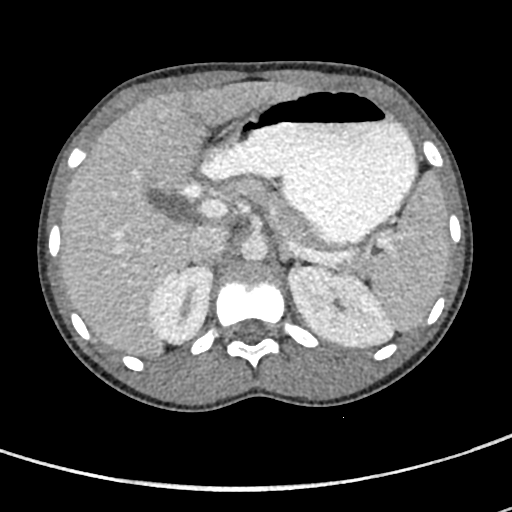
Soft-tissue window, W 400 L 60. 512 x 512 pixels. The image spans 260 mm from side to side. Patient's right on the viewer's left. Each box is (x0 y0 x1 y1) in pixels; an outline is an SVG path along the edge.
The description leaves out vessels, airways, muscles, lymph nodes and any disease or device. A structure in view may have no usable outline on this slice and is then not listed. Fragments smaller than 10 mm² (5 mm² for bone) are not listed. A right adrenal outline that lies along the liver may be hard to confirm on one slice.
Transverse CT slice, boy aged 8, with contrast.
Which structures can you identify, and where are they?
- Liver: outline M254 81L285 83L307 91L281 97L219 124L205 140L188 177L177 192L157 186L145 189L144 200L149 207L171 221L191 220L194 223L187 239L188 261L165 275L149 295L148 325L164 353L158 358H141L113 347L83 319L62 275L63 215L73 173L97 138L145 100L161 94Z
- Gallbladder: outline M149 188H157L181 199L189 208L188 215L181 219H172L162 211L150 205L146 199V191Z
- Right kidney: outline M195 266H206L212 273L203 323L197 333L185 343L174 344L163 341L154 332L150 320L152 294L171 273Z
- Duodenum: (183 179 203 201)
- Stomach: outline M314 89L348 90L376 101L401 122L417 155L418 177L407 200L368 239L350 247H331L265 177L247 175L205 184L194 173L202 151L225 138L244 115Z
- Spinal canal: outline M246 320H256L260 322L263 326L264 335L257 343H245L238 336V328Z
- Pancreas: outline M261 190H270L281 197L326 245L324 247L306 246L284 239L275 234L266 212L248 197L249 192Z; outline M364 250L369 251L371 255L369 270L366 278L363 279L357 274L346 271L339 266L345 260L356 256Z
- Left adrenal gland: (280 253 286 260)
- Left kidney: outline M298 266H325L357 277L385 312L393 329L392 336L383 343L365 348L344 347L317 336L300 315L290 292L289 271Z
- Spleen: outline M430 169L438 176L447 210L445 276L439 295L425 319L411 329L398 330L372 288V259L396 248V232L404 210L421 177Z
- Bones: (49 227 59 254); (68 149 84 167); (72 314 88 338); (124 356 142 370); (192 331 215 353); outline M233 282L244 284L250 288L261 283L274 286L279 291L283 300V311L278 320L269 322L250 317L229 325L222 324L218 318L216 302L221 289Z; outline M265 339H270L275 342L277 345V350L275 352L264 354L255 364H252L247 359L241 356L231 355L228 352V347L233 342H242L252 346L258 344Z; outline M288 324L297 326L307 331L314 337L317 342L316 344L312 347H308L296 341L287 332L285 328Z; (375 345 395 359); (424 142 441 165); (428 299 443 322); (450 217 459 240)
- Skin surface: outline M275 60L338 62L368 68L396 82L420 105L447 142L465 189L473 241L471 272L465 295L452 323L432 351L401 378L361 399L332 406H304L256 397L195 412L168 410L143 403L108 385L79 360L58 331L46 305L38 273L37 240L42 201L52 166L62 146L87 113L110 91L135 76L181 64Z